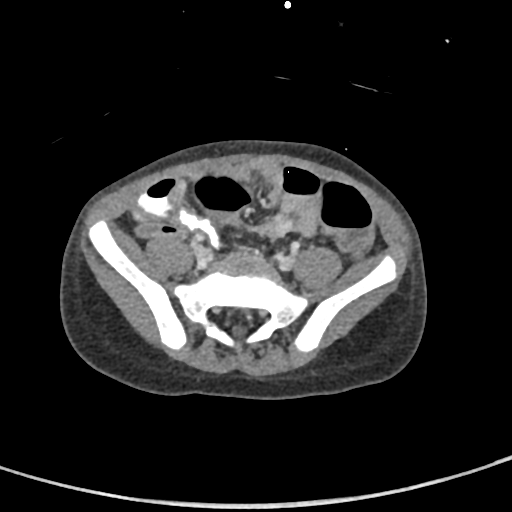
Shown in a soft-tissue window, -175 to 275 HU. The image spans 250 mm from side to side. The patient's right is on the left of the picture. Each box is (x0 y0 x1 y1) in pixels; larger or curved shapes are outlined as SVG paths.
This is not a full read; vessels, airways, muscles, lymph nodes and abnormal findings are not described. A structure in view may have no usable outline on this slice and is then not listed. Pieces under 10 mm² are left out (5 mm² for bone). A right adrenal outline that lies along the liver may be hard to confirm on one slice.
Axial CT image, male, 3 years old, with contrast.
On this slice:
Small intestine at outline M178 178H182L187 184L188 188L185 194V199L188 203L199 214L208 219L216 227L221 243V247L218 251H216L211 246L207 235L204 232L193 234L184 227L172 223L169 220L175 208L173 194L177 188Z; outline M248 159L287 162L312 170L322 177L318 202L319 223L313 237L290 232L279 239L271 240L244 228L245 223L260 224L278 211L268 198V189L261 183H245L230 174L206 173L195 180L189 176L205 168Z. Large intestine: (130 176 187 238); (193 175 252 229); outline M325 179L339 180L356 186L371 205L376 222L375 239L366 255L361 259H354L343 253L338 248L336 239L322 230L320 199Z. The bones are at outline M100 221L105 223L115 243L127 258L165 291L185 335V341L179 348L174 349L163 342L154 315L143 296L94 246L90 238V229Z; outline M216 272L234 277H265L291 294L303 298L306 305L287 324L257 341L249 339L271 318L267 310L237 305L209 307L205 312L207 321L231 340L230 344L224 343L210 336L202 323L192 320L186 314L175 293L178 286L195 284Z; outline M386 257H389L395 265L394 277L390 281L361 294L343 306L326 326L318 344L314 348L308 351L299 349L295 342L296 339L316 308L323 301L360 281Z. The skin surface is at outline M224 140H279L328 148L352 160L376 178L401 203L419 237L427 290L423 332L415 352L402 369L388 379L364 387L293 399L161 395L131 387L101 373L76 352L60 314V274L66 244L86 203L109 184L169 154Z.